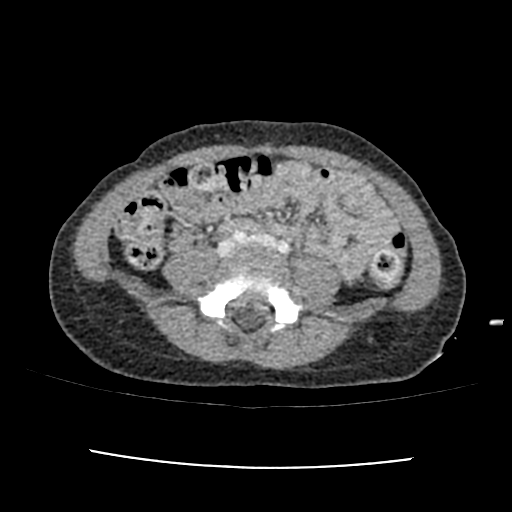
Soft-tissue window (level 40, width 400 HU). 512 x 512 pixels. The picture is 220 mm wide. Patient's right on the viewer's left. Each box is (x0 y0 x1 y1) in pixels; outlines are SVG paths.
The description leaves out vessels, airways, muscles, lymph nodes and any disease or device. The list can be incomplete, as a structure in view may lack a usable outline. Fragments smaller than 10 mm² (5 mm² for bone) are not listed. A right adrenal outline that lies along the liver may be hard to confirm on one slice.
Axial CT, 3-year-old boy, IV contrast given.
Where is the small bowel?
Outline M283 158L319 167L348 169L364 177L399 219L407 240V258L387 246L379 247L368 258L362 276L350 283L327 260L307 256L302 241L294 237L244 228L203 247L182 251L169 249L168 232L172 222L190 229L195 227L172 208L165 191L238 196L261 190L272 182L276 163Z.
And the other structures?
Large bowel: outline M152 189L158 190L167 204L164 215L163 255L155 269L140 270L131 266L127 261L122 243L114 233V224L118 211L125 203Z; outline M249 153H264L269 155L273 161V176L266 186L259 189L229 194L197 189H162L158 186V181L165 174L184 164Z; (368 248 404 290)
Bone: outline M240 275L245 280L252 281L253 282L251 285L245 288L238 295L230 299L225 304L223 317L220 318L206 315L201 310V302L198 299L206 296L213 291L218 284H223L226 281L237 278Z; outline M265 280L267 284L285 290L292 302L297 306H300V308L297 311V317L294 321L291 323H285L282 327L274 330L272 329L278 323L275 320V308L269 301L267 292L265 291L266 287L263 286L258 289L256 286L260 283L262 284Z
Body surface (skin): outline M236 120L316 122L344 128L379 148L418 186L451 236L465 278L464 300L455 328L438 356L419 373L392 383L322 389L167 385L109 371L83 354L65 334L50 300L49 266L54 242L68 217L104 177L157 140L192 126Z